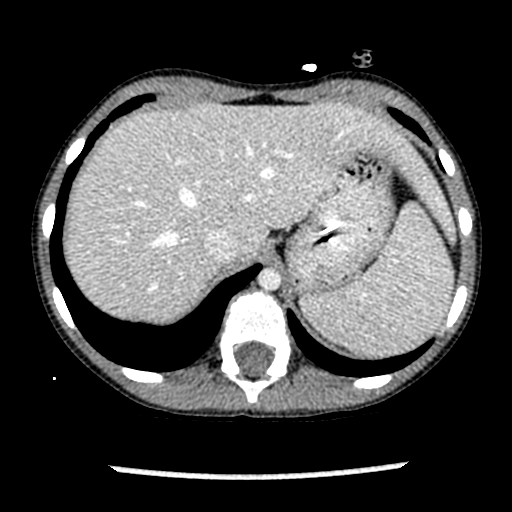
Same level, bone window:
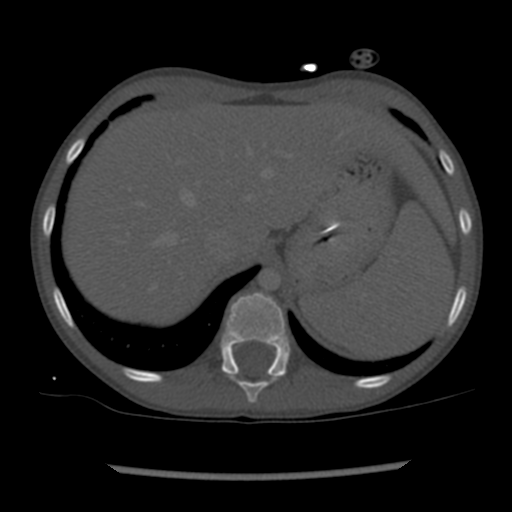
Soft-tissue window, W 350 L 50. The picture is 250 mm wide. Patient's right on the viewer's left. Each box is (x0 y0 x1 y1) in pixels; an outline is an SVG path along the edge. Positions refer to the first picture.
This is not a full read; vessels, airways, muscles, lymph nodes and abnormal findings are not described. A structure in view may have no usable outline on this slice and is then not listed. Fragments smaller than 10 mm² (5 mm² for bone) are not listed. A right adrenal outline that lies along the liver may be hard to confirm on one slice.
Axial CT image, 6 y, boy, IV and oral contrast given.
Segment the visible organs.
Vertebral canal: outline M239 343H255L267 346L271 350L273 354V359L262 375H248L240 368L234 354L235 347Z. Right lung: outline M77 159L79 164L67 190L61 222V257L83 299L108 318L152 328L173 326L194 312L225 280L258 267V271L228 299L213 338L190 363L163 371L123 365L100 352L76 324L54 277L50 238L60 189L68 169Z; outline M103 122H106V127L93 140L90 147L87 150H85L90 135Z; (110 97 145 118). The left lung is at outline M289 314L295 317L305 332L320 346L348 360L357 362H378L381 360H389L397 356H404L418 349H421V352L402 367L384 373H377L374 375H344L342 373H335L319 365L302 350L290 327V322L288 320Z; outline M393 111L400 112L404 116L411 119L420 128L422 132L421 135L395 117L392 113Z. Liver: outline M162 99L242 107L348 103L364 108L395 131L425 163L451 215L454 227L451 237L447 236L432 208L397 167L382 154L366 150L350 164L347 173L326 189L304 217L289 225L268 228L262 242L247 259L220 268L191 307L179 316L151 323L112 315L85 295L70 271L64 244L66 213L76 177L108 128L149 102Z. Spleen: outline M412 200L427 214L451 260L454 286L448 307L436 329L416 346L375 358L352 355L314 331L301 314L296 300L301 295L336 290L369 268L380 255L400 211Z. Stomach: outline M366 153L383 159L391 169L388 177L393 217L385 239L373 257L349 279L331 287L301 290L287 265L288 238L311 217L329 191L349 175L351 168Z. The bone is at (42 205 54 236); (52 288 73 327); (65 138 84 163); (123 368 161 382); outline M254 292L269 296L281 309L289 355L285 373L271 381L272 377L267 370L275 357L276 349L272 345L252 339L232 346L233 357L239 369L234 375L236 380L252 383L262 380L269 382L257 394L256 400L249 402L245 391L222 370L223 358L220 345L231 305L240 296L251 295Z; (355 375 390 388); (439 149 454 175); outline M462 286L465 288L466 291V299L456 320L449 326L447 324L448 314L456 292L458 288Z; (458 208 471 234). Body surface (skin) at outline M351 66L373 69L407 91L449 140L469 177L481 221V270L471 315L457 340L429 370L392 397L362 409L300 419L267 421L177 415L145 407L118 392L87 367L61 338L45 309L36 278L31 236L34 208L44 180L65 141L112 90L149 70L185 68L242 81L272 83Z.